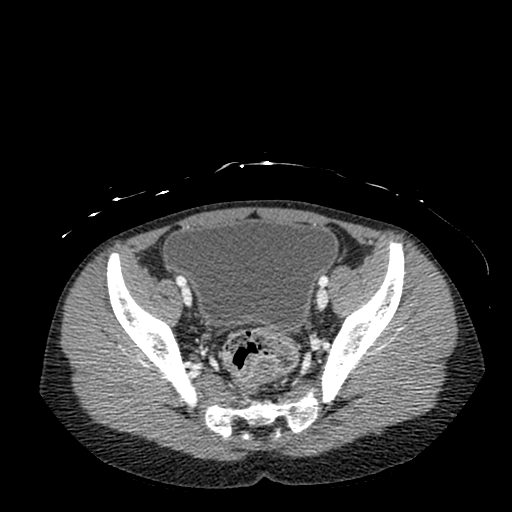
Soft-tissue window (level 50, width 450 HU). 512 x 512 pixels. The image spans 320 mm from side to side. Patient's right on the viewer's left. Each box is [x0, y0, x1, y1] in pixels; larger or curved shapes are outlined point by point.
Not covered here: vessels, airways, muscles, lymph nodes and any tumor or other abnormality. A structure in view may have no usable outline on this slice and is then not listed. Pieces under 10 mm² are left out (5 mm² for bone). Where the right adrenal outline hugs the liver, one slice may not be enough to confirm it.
Axial CT, male aged 11, with intravenous and oral contrast.
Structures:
Bladder: outline 241,220 283,221 322,227 335,238 335,257 313,285 307,319 300,329 288,332 273,325 257,323 208,326 198,310 191,280 166,265 163,246 170,234 185,228
Rectum: outline 260,327 272,327 294,340 298,346 298,358 290,371 268,383 261,384 254,393 250,394 231,378 221,354 232,333
Bone: outline 113,253 119,256 123,280 134,301 143,310 165,322 171,330 184,370 195,391 194,405 184,400 164,373 137,346 115,316 107,285 107,265; outline 309,392 313,394 312,396 317,402 317,415 307,427 298,432 292,430 288,423 288,418 284,414 277,415 268,423 266,422 269,419 262,416 247,419 243,416 233,414 228,423 231,432 225,438 219,432 211,429 206,423 206,411 210,406 217,405 220,408 241,410 248,408 253,403 282,405 285,403 298,402; outline 391,242 401,245 404,258 402,292 396,310 386,328 347,374 333,399 325,402 322,399 321,378 329,351 345,319 367,303 380,288 387,271
Body surface (skin): outline 259,199 298,200 336,208 394,224 420,240 446,272 465,304 482,353 483,368 479,379 447,424 412,457 358,479 321,485 283,485 263,481 241,488 199,489 158,483 112,466 69,430 50,407 40,388 48,330 66,282 98,245 124,230 195,206